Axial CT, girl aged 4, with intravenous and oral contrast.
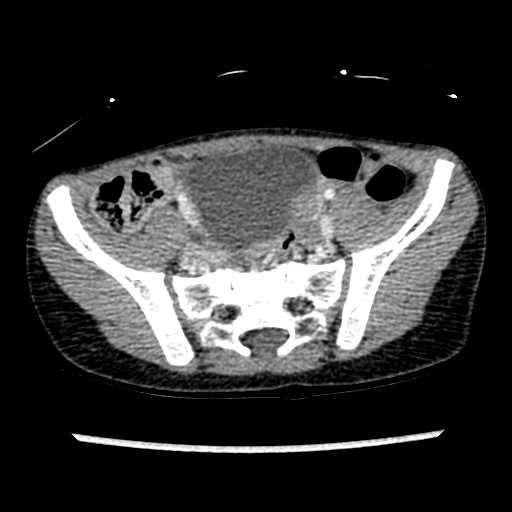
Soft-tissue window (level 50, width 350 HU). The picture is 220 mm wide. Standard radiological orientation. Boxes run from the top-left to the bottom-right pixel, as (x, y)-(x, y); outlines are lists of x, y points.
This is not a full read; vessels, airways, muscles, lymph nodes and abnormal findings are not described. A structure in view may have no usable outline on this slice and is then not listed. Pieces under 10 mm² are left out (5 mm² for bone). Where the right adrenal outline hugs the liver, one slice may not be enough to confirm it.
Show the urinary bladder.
Outline (262, 147) (289, 147) (309, 157) (311, 181) (284, 226) (272, 237) (244, 244) (220, 239) (204, 223) (184, 185) (184, 174) (202, 158).
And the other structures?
Large intestine: outline (130, 164) (144, 164) (162, 173) (169, 183) (172, 198) (166, 205) (155, 208) (132, 235) (121, 238) (112, 234) (96, 220) (90, 210) (89, 196) (98, 179); outline (339, 143) (364, 146) (396, 161) (409, 175) (405, 194) (397, 201) (380, 205) (349, 188) (330, 186) (323, 192) (314, 218) (288, 256) (267, 265) (246, 260) (242, 255) (248, 246) (273, 239) (289, 223) (314, 182) (316, 153)
Small intestine: (150, 155)-(167, 169)
Bones: outline (60, 186) (68, 188) (76, 217) (101, 250) (127, 268) (161, 272) (164, 275) (163, 284) (193, 353) (187, 363) (177, 365) (168, 361) (150, 323) (132, 295) (112, 275) (86, 258) (65, 238) (47, 201) (48, 196); outline (341, 259) (345, 265) (341, 289) (331, 305) (317, 308) (311, 299) (301, 295) (283, 299) (281, 306) (292, 317) (316, 311) (325, 318) (325, 325) (315, 337) (294, 346) (285, 354) (279, 354) (278, 349) (290, 335) (285, 328) (276, 326) (264, 325) (242, 332) (237, 338) (249, 350) (246, 356) (234, 349) (208, 345) (200, 335) (205, 325) (210, 321) (231, 324) (242, 314) (241, 308) (234, 303) (217, 303) (211, 307) (208, 317) (190, 318) (181, 308) (172, 282) (174, 276) (196, 278) (218, 269) (262, 272) (290, 262) (321, 265); outline (439, 159) (453, 164) (441, 209) (431, 223) (390, 262) (374, 294) (359, 341) (353, 348) (343, 348) (337, 340) (353, 265) (351, 255) (379, 245) (398, 232) (424, 198) (434, 166)
Skin surface: outline (270, 126) (310, 128) (356, 138) (434, 144) (450, 150) (466, 164) (483, 197) (487, 237) (471, 328) (460, 351) (437, 365) (370, 383) (249, 393) (178, 393) (147, 389) (91, 374) (66, 360) (54, 347) (38, 318) (26, 275) (28, 223) (44, 186) (66, 170) (106, 162) (179, 138) (220, 130)